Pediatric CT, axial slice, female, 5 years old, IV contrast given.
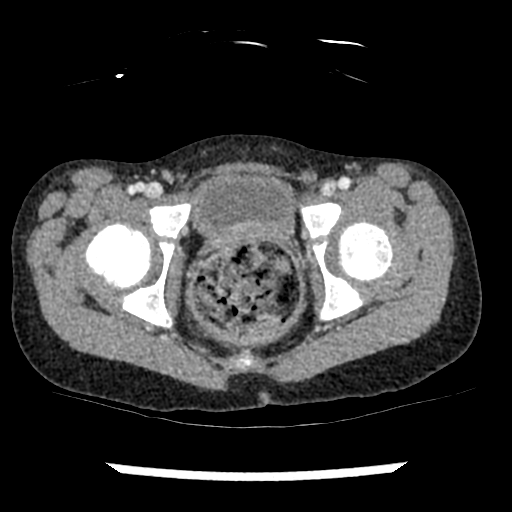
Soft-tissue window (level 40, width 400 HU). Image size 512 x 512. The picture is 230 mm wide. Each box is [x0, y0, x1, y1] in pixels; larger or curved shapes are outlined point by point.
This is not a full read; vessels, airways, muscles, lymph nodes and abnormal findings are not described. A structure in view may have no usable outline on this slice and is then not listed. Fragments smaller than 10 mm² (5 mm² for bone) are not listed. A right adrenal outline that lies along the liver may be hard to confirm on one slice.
On this slice:
Right femoral head: outline 117,223 139,230 150,245 150,266 147,273 140,281 127,288 115,287 103,280 90,268 85,256 92,238 106,226; about 6.6 cm² on this slice
Rectum: outline 253,235 278,238 292,249 306,282 303,308 293,329 276,341 259,346 223,344 210,337 196,320 189,302 190,286 210,253 228,242; about 21.1 cm² on this slice
Urinary bladder: outline 230,174 263,176 277,180 290,189 294,201 294,217 284,234 209,237 200,232 194,219 194,201 198,189 209,178; about 11.3 cm² on this slice
Left femoral head: outline 359,222 370,223 381,228 385,232 391,247 392,255 388,269 373,279 354,278 343,269 340,263 339,243 342,234 349,226; about 5.1 cm² on this slice
Other bones: outline 160,242 166,242 168,244 173,244 174,246 163,286 164,306 171,320 171,324 168,327 153,324 122,307 125,296 140,288 153,285 160,277 163,267 163,252 159,245; [150, 203, 190, 238]; [302, 203, 340, 238]; outline 325,241 326,246 323,259 326,269 336,278 341,278 344,280 357,292 362,301 362,303 355,309 331,319 323,319 320,316 326,297 325,284 320,265 313,249 314,245 319,245
Outer skin contour: outline 231,134 272,136 338,154 398,158 421,164 437,174 452,190 464,212 477,262 481,310 476,332 467,348 442,369 398,391 224,413 143,409 69,391 42,376 24,354 12,322 12,234 18,212 32,187 47,172 69,161 105,159 139,162 199,140